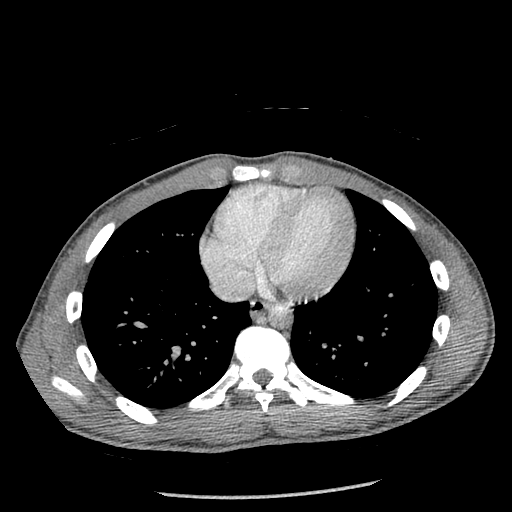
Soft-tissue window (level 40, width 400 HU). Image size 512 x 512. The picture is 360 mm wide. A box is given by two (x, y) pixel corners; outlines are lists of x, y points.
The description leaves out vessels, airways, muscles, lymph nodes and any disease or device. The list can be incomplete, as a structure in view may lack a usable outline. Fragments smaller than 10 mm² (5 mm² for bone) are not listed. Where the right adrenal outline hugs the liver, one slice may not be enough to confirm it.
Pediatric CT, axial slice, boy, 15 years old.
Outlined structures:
The spinal canal is at (253, 370)-(271, 384). Right lung: outline (217, 188) (227, 191) (197, 240) (199, 265) (207, 279) (207, 287) (217, 299) (228, 304) (248, 304) (250, 323) (238, 331) (227, 367) (212, 385) (175, 405) (144, 405) (127, 397) (107, 379) (88, 346) (82, 325) (82, 302) (88, 277) (110, 237) (133, 216) (185, 192) with a hole (135, 319) (148, 326) (143, 330) (136, 328) (131, 324) with a hole (121, 321) (127, 321) (128, 324) (116, 329) (115, 326) with a hole (177, 344) (182, 347) (182, 355) (174, 363) (176, 370) (169, 365) (160, 377) (159, 371) (164, 367) (162, 362) (171, 352) (169, 348) with a hole (186, 353) (192, 357) (188, 362) (183, 360) with a hole (155, 374) (158, 379) (148, 388) (147, 385). The left lung is at outline (349, 190) (376, 202) (406, 228) (427, 263) (437, 293) (431, 338) (421, 360) (392, 389) (367, 397) (339, 391) (309, 377) (298, 366) (290, 345) (296, 307) (311, 302) (316, 304) (328, 294) (344, 275) (354, 254) (358, 222) (347, 195) with a hole (357, 333) (364, 337) (362, 342) (355, 338) with a hole (323, 341) (328, 343) (325, 350) (320, 346) with a hole (331, 345) (338, 349) (334, 360) (330, 357). Heart: outline (258, 181) (328, 185) (338, 188) (347, 197) (355, 219) (353, 251) (339, 278) (323, 295) (299, 303) (285, 303) (261, 296) (227, 301) (212, 291) (199, 254) (204, 228) (232, 189). Esophagus: (249, 299)-(266, 318). Bones at outline (56, 378) (65, 380) (76, 388) (80, 393) (78, 395) (69, 393) (54, 385) (53, 382); (66, 292)-(81, 321); (76, 346)-(95, 380); outline (108, 224) (111, 224) (113, 226) (111, 234) (100, 250) (92, 258) (87, 260) (86, 253) (88, 248) (98, 232); outline (119, 398) (126, 398) (142, 406) (151, 414) (155, 420) (152, 423) (142, 423) (130, 417) (123, 412) (118, 406) (117, 402); outline (253, 326) (274, 330) (285, 339) (289, 351) (286, 365) (293, 363) (311, 380) (348, 396) (351, 401) (342, 405) (331, 405) (309, 399) (304, 405) (300, 405) (290, 391) (274, 388) (269, 391) (272, 398) (265, 411) (256, 398) (256, 392) (249, 388) (240, 388) (238, 385) (241, 379) (238, 378) (226, 390) (220, 403) (206, 409) (193, 407) (193, 399) (218, 382) (232, 366) (241, 365) (242, 362) (236, 354) (236, 342) (244, 330) with a hole (263, 367) (273, 376) (266, 392) (252, 379) (252, 374); (234, 166)-(268, 179); outline (386, 200) (393, 202) (399, 206) (409, 216) (414, 227) (409, 227) (397, 218) (385, 206) (384, 201); outline (419, 368) (423, 368) (425, 370) (425, 374) (419, 384) (402, 399) (395, 403) (391, 403) (396, 396) (400, 385); (430, 262)-(448, 289); (433, 316)-(449, 344). Skin surface: outline (288, 150) (344, 162) (397, 188) (431, 212) (462, 244) (481, 275) (495, 324) (493, 348) (477, 380) (454, 400) (414, 421) (375, 435) (343, 441) (262, 445) (202, 454) (113, 447) (70, 430) (36, 387) (18, 349) (20, 330) (36, 295) (70, 236) (109, 198) (181, 162) (208, 154) (264, 156).